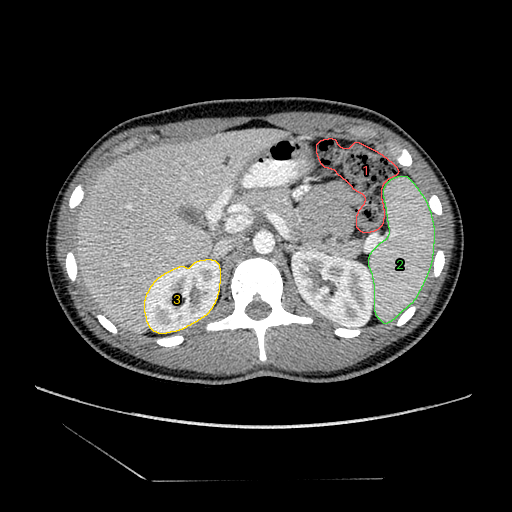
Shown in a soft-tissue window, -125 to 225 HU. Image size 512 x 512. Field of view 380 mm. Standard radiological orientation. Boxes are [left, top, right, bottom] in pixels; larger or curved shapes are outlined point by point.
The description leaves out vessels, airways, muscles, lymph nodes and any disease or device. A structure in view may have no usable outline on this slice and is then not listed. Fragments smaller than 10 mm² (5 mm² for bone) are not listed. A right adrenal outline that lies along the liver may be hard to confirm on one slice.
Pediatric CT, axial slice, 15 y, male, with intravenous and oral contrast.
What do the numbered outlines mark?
1: large intestine
2: spleen
3: right kidney
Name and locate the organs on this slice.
- Liver: outline 258,128 290,133 256,156 204,210 183,206 177,211 184,222 211,236 211,251 205,257 166,269 150,283 143,299 143,316 148,328 145,333 134,333 118,325 90,294 78,256 78,220 92,184 107,166 128,154 219,133; about 110.7 cm² on this slice
- Right kidney: outline 205,259 215,260 220,268 219,291 212,308 206,315 182,329 166,333 153,331 146,321 144,312 144,300 150,286 158,277 174,268 179,266 188,268 194,262; about 22.9 cm² on this slice
- Gallbladder: [179, 208, 203, 225]; about 1.7 cm² on this slice
- Duodenum: outline 227,187 231,187 233,189 233,192 217,226 215,229 210,229 206,221 206,210; about 3.3 cm² on this slice
- Pancreas: outline 280,187 287,187 289,189 295,224 303,237 328,243 346,243 362,239 363,247 359,255 354,258 347,257 294,243 290,240 290,232 286,223 279,215 269,211 259,214 247,203 236,199 237,196 241,194; about 12.0 cm² on this slice
- Stomach: outline 285,139 296,139 307,143 314,153 315,168 303,177 286,184 263,188 242,188 239,179 243,172 267,149; about 14.5 cm² on this slice
- Spinal canal: [246, 301, 269, 318]
- Small intestine: outline 336,180 343,181 362,198 353,217 351,234 345,241 308,237 302,233 296,221 291,193 294,188 303,184 319,184; about 18.7 cm² on this slice
- Left kidney: outline 303,249 357,261 367,268 372,284 372,308 371,315 364,325 340,325 319,313 302,298 294,280 291,257 295,251; about 26.0 cm² on this slice
- Large intestine: outline 328,138 335,139 343,148 359,142 382,154 397,167 398,173 389,178 381,189 384,218 378,229 362,232 356,227 356,215 364,203 364,196 353,189 333,169 324,167 320,163 316,153 316,144; about 20.4 cm² on this slice
- Spleen: outline 397,176 407,176 427,202 434,226 433,254 416,298 394,319 383,323 374,311 374,284 368,257 389,233 383,188; about 36.3 cm² on this slice
- Skeleton: [65, 253, 77, 279]; [69, 186, 83, 207]; [97, 315, 116, 333]; [157, 335, 183, 347]; outline 252,258 272,262 279,272 282,280 280,298 282,307 291,314 309,317 312,320 311,323 305,324 292,322 268,327 264,334 266,356 264,360 259,357 257,336 253,328 238,327 220,330 207,328 208,324 219,321 233,312 234,299 231,281 234,272 240,263 with a hole 256,292 272,308 266,318 259,320 253,320 244,313 245,307; [335, 327, 359, 338]; outline 410,307 415,308 412,316 403,324 398,325 397,322 400,316; [398, 150, 411, 166]; [429, 195, 442, 214]; [433, 251, 444, 276]
- Outer skin contour: outline 282,97 332,100 373,110 403,129 435,163 453,194 463,231 459,274 441,314 414,345 390,362 357,377 329,383 291,381 281,377 256,377 227,385 170,383 132,373 109,361 92,348 71,324 56,298 48,274 48,222 66,178 98,139 131,118 210,100